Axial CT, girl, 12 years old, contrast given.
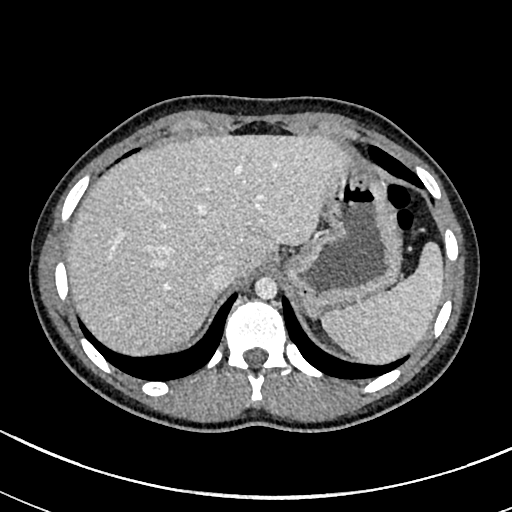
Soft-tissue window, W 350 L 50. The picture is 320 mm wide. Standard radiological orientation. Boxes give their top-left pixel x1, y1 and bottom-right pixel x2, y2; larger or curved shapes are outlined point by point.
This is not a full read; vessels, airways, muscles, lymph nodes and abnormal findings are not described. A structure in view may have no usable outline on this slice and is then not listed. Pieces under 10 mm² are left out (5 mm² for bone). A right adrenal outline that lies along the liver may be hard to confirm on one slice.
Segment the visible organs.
Spinal canal: x1=244 y1=347 x2=267 y2=366
Right lung: outline [232, 297, 215, 350, 200, 367, 180, 377, 145, 379, 131, 375, 111, 363, 94, 346, 86, 334, 89, 333, 108, 350, 129, 358, 151, 358, 179, 354, 195, 346, 206, 335, 218, 311]
Left lung: outline [285, 300, 303, 333, 322, 352, 350, 364, 387, 366, 395, 363, 395, 366, 384, 373, 369, 377, 337, 377, 315, 367, 300, 352, 298, 346, 290, 336, 284, 317]; outline [372, 147, 378, 148, 402, 164, 419, 179, 420, 184, 417, 185, 403, 177, 399, 177, 385, 169, 379, 163, 377, 163, 370, 153, 370, 149]
Liver: outline [216, 135, 322, 136, 341, 146, 356, 162, 337, 172, 325, 186, 311, 234, 294, 245, 279, 244, 265, 263, 253, 267, 230, 284, 215, 300, 204, 322, 187, 342, 175, 349, 151, 355, 130, 355, 110, 349, 87, 328, 72, 299, 67, 275, 67, 242, 74, 216, 97, 180, 118, 162, 160, 144]
Spleen: outline [428, 241, 435, 242, 440, 250, 442, 291, 433, 319, 422, 338, 405, 355, 388, 363, 364, 361, 347, 353, 327, 334, 320, 318, 406, 279, 418, 267, 422, 248]
Stomach: outline [353, 167, 370, 172, 381, 184, 401, 243, 399, 277, 387, 287, 365, 297, 308, 317, 281, 265, 295, 256, 304, 244, 331, 229, 322, 213, 324, 196, 332, 181]
Large intestine: x1=385 y1=181 x2=415 y2=232
Bones: x1=55 y1=263 x2=67 y2=299; outline [86, 176, 88, 178, 86, 188, 72, 212, 66, 219, 63, 219, 62, 209, 66, 197, 70, 190, 81, 179]; outline [83, 339, 91, 344, 102, 356, 109, 369, 108, 372, 104, 371, 89, 358, 82, 346, 81, 341]; x1=142 y1=382 x2=167 y2=396; x1=208 y1=351 x2=221 y2=367; outline [248, 302, 266, 304, 280, 316, 285, 335, 282, 352, 286, 364, 284, 366, 264, 367, 263, 365, 269, 354, 259, 346, 254, 346, 242, 353, 242, 357, 247, 364, 246, 368, 232, 366, 228, 363, 230, 355, 226, 336, 228, 321, 238, 307]; x1=248 y1=375 x2=263 y2=400; outline [289, 344, 293, 344, 301, 356, 321, 374, 319, 376, 309, 376, 296, 367, 290, 361, 286, 351, 286, 348]; outline [394, 370, 398, 370, 399, 375, 391, 383, 373, 392, 365, 391, 365, 388, 371, 382, 380, 376]; outline [416, 168, 421, 168, 425, 170, 435, 180, 440, 191, 440, 196, 438, 198, 435, 197, 426, 187, 418, 175]; outline [447, 301, 451, 304, 449, 317, 441, 332, 436, 336, 434, 325, 440, 310]; x1=445 y1=230 x2=457 y2=259
Skin surface: outline [196, 94, 250, 98, 319, 96, 352, 102, 394, 123, 446, 174, 459, 194, 475, 232, 479, 281, 473, 314, 463, 342, 451, 363, 426, 389, 378, 417, 334, 431, 304, 433, 252, 426, 203, 433, 162, 425, 121, 409, 82, 382, 59, 357, 36, 314, 28, 278, 32, 236, 44, 205, 76, 161, 122, 122, 163, 100]